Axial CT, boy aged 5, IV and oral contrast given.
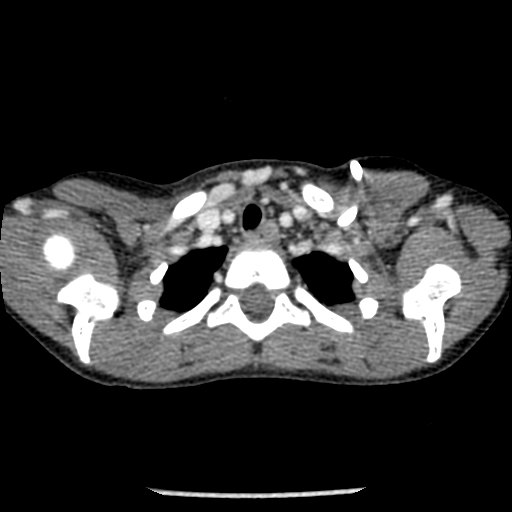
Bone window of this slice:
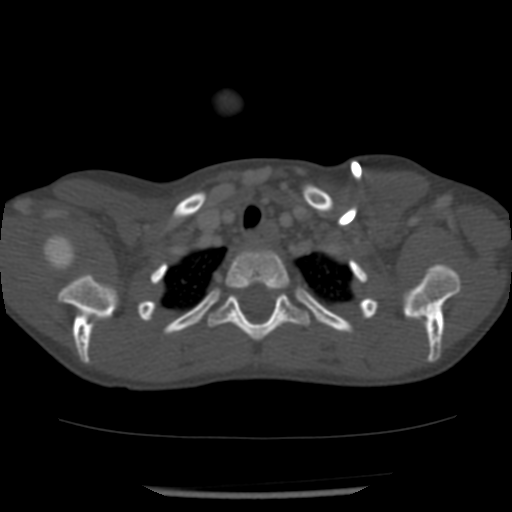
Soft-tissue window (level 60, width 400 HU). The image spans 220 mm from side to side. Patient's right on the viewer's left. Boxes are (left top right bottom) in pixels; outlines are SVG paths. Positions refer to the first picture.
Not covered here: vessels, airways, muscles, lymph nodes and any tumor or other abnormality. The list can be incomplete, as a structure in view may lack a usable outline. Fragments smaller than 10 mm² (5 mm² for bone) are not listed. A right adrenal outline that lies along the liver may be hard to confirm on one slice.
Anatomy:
The spinal canal is at (243 286 271 321). Right lung at outline M207 246H223L227 252L205 296L192 308L182 312H173L163 308L159 303V298L162 290V280L169 266L191 247Z; 5.5 cm². Left lung: (296 252 352 303); 3.8 cm². The esophagus is at (244 220 279 245); 1.2 cm². The bones are at (44 235 74 268); outline M88 273L97 282L109 285L116 291L117 305L110 317L97 319L94 322L88 348L89 361L86 363L80 358L72 335V326L78 310L70 303L58 301V293L76 278Z; (137 300 155 321); (150 262 167 284); outline M216 288L220 291L218 299L209 307L199 321L178 332H173L170 334L164 333V328L171 321L193 309L212 290Z; (174 192 206 216); outline M282 293L287 296L292 305L307 312L310 321L307 325L286 322L257 340L250 337L230 322L213 326L208 325L207 320L209 314L215 312L230 295H234L237 298L240 309L250 322L262 323L270 316L274 308L275 299Z; (225 250 289 289); outline M298 287L306 291L325 308L348 321L352 327V331L341 332L319 322L313 313L296 298L295 291Z; (302 184 333 215); (349 259 367 282); (359 297 377 318); outline M434 264H444L454 270L459 276L461 287L456 294L443 303L444 330L439 356L433 361H428L429 346L424 325L420 319L405 316L403 312V295L417 285L426 270Z. Skin surface: outline M372 155L402 158L473 188L491 198L510 215V299L490 327L461 358L431 376L387 385H338L254 378L169 389L115 387L91 381L70 370L25 331L1 303V211L17 197L65 176L85 171H106L167 181L235 160L269 158L335 164Z.